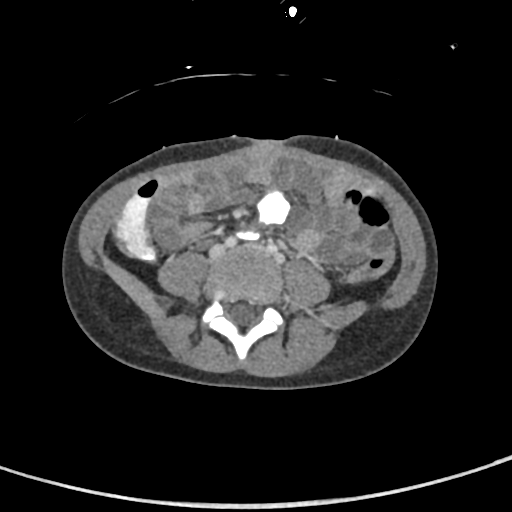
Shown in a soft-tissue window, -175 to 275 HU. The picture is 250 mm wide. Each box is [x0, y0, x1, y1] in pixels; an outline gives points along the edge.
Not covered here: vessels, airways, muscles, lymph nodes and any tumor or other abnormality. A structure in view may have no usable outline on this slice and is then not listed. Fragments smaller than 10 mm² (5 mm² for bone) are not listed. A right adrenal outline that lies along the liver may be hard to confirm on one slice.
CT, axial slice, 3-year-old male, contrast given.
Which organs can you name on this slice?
Large bowel and small bowel.
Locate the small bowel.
Outline 262,155 317,162 374,183 380,196 350,186 341,192 340,203 355,211 366,228 388,227 395,245 357,263 337,265 315,258 287,231 277,227 263,226 258,239 241,239 235,232 249,225 257,214 250,203 195,213 196,217 212,222 213,226 180,248 163,250 157,245 148,218 151,202 161,187 161,175.
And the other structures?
- Large bowel: outline 152,177 156,177 160,181 160,185 151,199 147,211 147,228 157,258 154,263 123,254 117,248 112,236 112,225 122,205 140,185; outline 350,188 354,188 363,194 370,194 380,198 389,213 389,222 381,227 366,226 361,221 357,210 351,209 342,203 341,199 344,191; outline 392,251 394,253 394,260 389,268 382,275 368,280 353,282 346,281 346,276 352,269 372,258 381,256
- Bone: outline 216,302 221,307 223,316 235,327 237,332 243,336 263,319 264,313 268,309 272,309 278,313 281,318 281,322 276,329 262,335 255,340 247,349 245,355 241,358 236,352 232,342 225,335 212,328 204,320 204,314 206,311
- Body surface (skin): outline 302,134 339,138 372,152 403,179 427,215 437,247 433,299 419,333 394,361 359,379 322,387 220,387 131,367 105,353 82,330 64,291 62,254 78,209 107,178 125,166 174,144 227,136 269,139